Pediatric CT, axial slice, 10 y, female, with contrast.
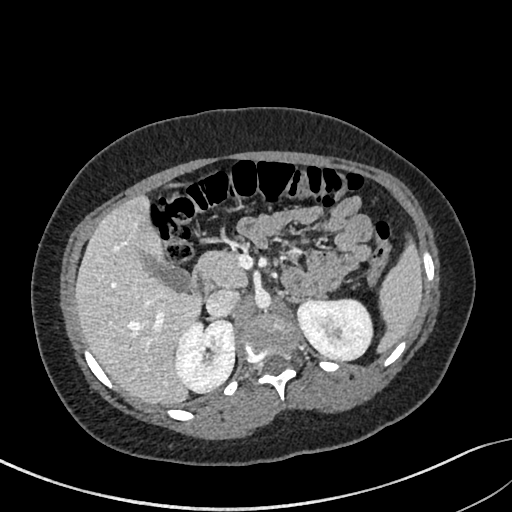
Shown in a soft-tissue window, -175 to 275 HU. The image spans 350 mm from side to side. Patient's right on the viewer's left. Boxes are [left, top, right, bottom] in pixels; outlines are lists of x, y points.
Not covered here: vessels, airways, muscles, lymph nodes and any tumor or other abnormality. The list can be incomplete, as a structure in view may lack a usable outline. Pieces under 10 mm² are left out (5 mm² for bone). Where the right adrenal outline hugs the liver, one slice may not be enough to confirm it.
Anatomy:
Spinal canal: outline 273,355 281,356 287,362 286,367 277,375 265,373 262,369 265,360
Liver: outline 141,195 148,199 148,220 162,254 160,257 137,246 134,257 140,271 148,279 177,294 196,298 200,304 199,316 179,332 172,351 173,370 187,397 167,404 151,403 136,397 107,373 84,336 75,296 76,280 92,233 112,211; [168, 183, 180, 185]
Gallbladder: outline 138,248 141,248 157,258 185,270 189,274 192,281 192,292 189,295 180,293 147,276 142,270 136,257 136,250
Spleen: outline 405,230 411,233 419,253 422,273 421,301 415,319 404,338 391,349 378,353 376,349 386,329 386,323 379,306 380,288 390,268 402,253 406,243
Pancreas: outline 209,251 223,251 236,254 239,267 247,278 247,284 244,287 227,287 222,286 212,280 198,265 200,256
Duodenum: outline 195,266 216,285 216,288 208,295 203,303 195,293 195,282 193,277 193,271
Small intestine: outline 350,195 361,199 360,213 372,222 371,251 361,267 348,273 341,285 329,293 290,295 280,277 281,270 287,265 305,271 306,252 310,248 331,250 334,247 335,233 323,229 318,218 307,224 289,223 268,240 267,249 256,247 236,230 236,223 243,216 311,206 330,211
Large intestine: outline 241,158 334,167 363,174 365,183 360,190 343,195 328,208 312,197 294,201 283,199 268,204 256,195 249,199 231,196 221,205 197,215 189,225 193,256 184,262 170,261 151,222 150,202 158,196 182,190; outline 379,218 386,220 390,225 390,241 393,245 393,250 389,262 381,275 378,291 376,292 368,285 367,273 368,260 373,252 374,247 374,224 375,221
Right kidney: outline 217,320 226,320 233,327 235,352 233,367 219,387 207,393 197,393 189,389 178,377 175,366 176,346 181,334 191,324 200,322 206,327
Left kidney: outline 339,299 354,299 362,303 372,323 372,336 367,349 362,355 350,361 331,359 321,354 303,333 297,317 298,307 307,300
Skeleton: outline 87,351 94,358 105,374 111,384 111,387 103,383 91,370 86,361 85,353; [168, 409, 193, 420]; [224, 381, 237, 395]; [246, 345, 266, 362]; outline 287,369 292,369 295,372 295,375 285,382 283,390 283,399 280,397 276,388 271,383 260,383 258,381 266,374 278,376; [320, 361, 338, 371]; [384, 342, 404, 365]; [423, 253, 433, 279]
Outer skin contour: outline 254,106 298,108 347,122 406,159 437,187 461,225 473,260 475,291 461,338 440,382 417,408 369,437 349,445 232,468 193,467 145,459 113,449 89,434 70,414 57,394 40,355 30,288 44,230 75,176 90,159 115,140 169,118